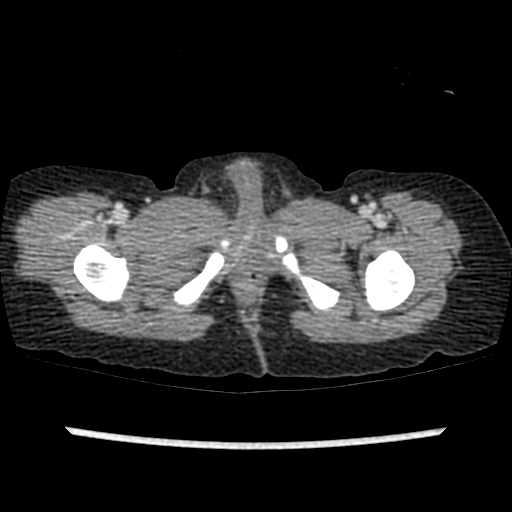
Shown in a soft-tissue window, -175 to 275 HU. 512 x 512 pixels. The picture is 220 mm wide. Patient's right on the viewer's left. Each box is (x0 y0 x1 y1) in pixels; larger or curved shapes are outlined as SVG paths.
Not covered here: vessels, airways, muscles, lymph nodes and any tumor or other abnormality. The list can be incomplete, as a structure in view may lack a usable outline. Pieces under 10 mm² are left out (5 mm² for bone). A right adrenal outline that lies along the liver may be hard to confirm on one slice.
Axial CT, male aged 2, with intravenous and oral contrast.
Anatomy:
| Structure | Location |
|---|---|
| Rectum | (236 263 263 303); 1.7 cm² |
| Right proximal femur | (73 244 128 300); 4.2 cm² |
| Left proximal femur | (366 250 414 310); 4.2 cm² |
| Other bones | outline M215 252H218L223 256V265L217 273L208 281L199 296L194 301L187 305L178 303L174 299V294L202 272L210 256Z; (221 239 229 248); (276 236 287 252); outline M289 253L293 254L300 275L307 276L321 282L339 293L337 301L332 306L327 309H320L314 305L300 277L283 263V257Z |
| Skin surface | outline M231 152L277 154L324 184H335L353 173L369 169L435 172L468 184L484 199L510 234V303L494 339L483 349L466 355L437 357L403 369L338 379L189 377L37 351L19 342L1 303L4 299L0 272L4 212L1 208L18 177L43 166L76 165L128 172L156 182H166L197 159Z |